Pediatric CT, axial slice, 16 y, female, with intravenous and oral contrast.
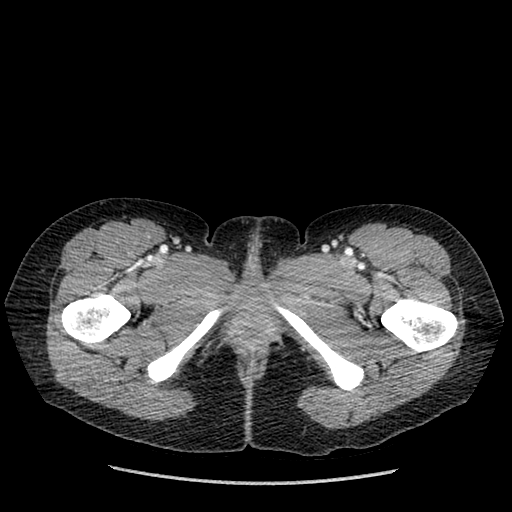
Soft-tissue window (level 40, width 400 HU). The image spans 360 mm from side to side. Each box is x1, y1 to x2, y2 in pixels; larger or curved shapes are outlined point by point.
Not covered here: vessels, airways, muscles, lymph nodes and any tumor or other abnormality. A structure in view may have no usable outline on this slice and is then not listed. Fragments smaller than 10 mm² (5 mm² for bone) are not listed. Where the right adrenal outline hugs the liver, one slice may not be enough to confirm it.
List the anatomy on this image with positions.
[{"structure": "right proximal femur", "location": ["x1=62 y1=295 x2=130 y2=341"]},
{"structure": "rectum", "location": ["x1=244 y1=335 x2=259 y2=355"]},
{"structure": "left proximal femur", "location": ["outline [405, 299, 450, 312, 455, 318, 456, 326, 449, 339, 436, 347, 416, 350, 387, 328, 383, 324, 381, 316, 395, 304]"]},
{"structure": "other bones", "location": ["outline [213, 310, 217, 311, 217, 317, 209, 329, 185, 353, 174, 372, 165, 379, 154, 381, 148, 374, 149, 364, 179, 345]", "outline [280, 308, 289, 310, 301, 318, 331, 349, 346, 360, 360, 367, 363, 371, 363, 376, 360, 382, 351, 389, 343, 389, 340, 387, 335, 382, 330, 368, 321, 354, 298, 333, 280, 312]"]},
{"structure": "outer skin contour", "location": ["outline [108, 198, 143, 198, 173, 204, 193, 212, 211, 226, 240, 216, 274, 216, 303, 228, 334, 210, 365, 204, 404, 204, 428, 210, 462, 234, 487, 272, 501, 309, 501, 325, 493, 349, 479, 379, 463, 402, 424, 425, 366, 449, 344, 449, 320, 456, 258, 449, 187, 453, 117, 437, 80, 421, 45, 399, 20, 354, 6, 310, 6, 296, 18, 267, 40, 234, 65, 214]"]}]